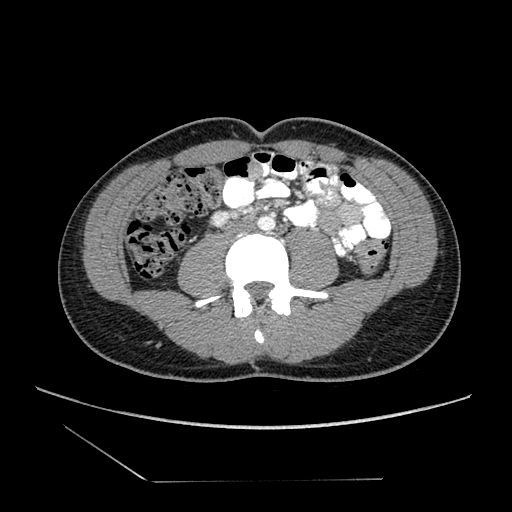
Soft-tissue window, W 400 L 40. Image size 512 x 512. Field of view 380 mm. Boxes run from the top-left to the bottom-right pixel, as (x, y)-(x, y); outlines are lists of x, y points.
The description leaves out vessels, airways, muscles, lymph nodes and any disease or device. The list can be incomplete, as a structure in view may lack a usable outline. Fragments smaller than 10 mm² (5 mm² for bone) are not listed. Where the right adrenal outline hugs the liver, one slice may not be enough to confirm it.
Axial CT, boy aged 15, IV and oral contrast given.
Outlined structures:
Large intestine: outline (198, 165) (216, 165) (221, 169) (220, 204) (206, 215) (187, 219) (184, 225) (188, 238) (182, 250) (160, 276) (143, 281) (134, 271) (126, 253) (124, 233) (128, 222) (138, 203) (168, 174) (179, 168); (353, 239)-(389, 276)
Duodenum: (211, 210)-(228, 225)
Small intestine: outline (261, 149) (327, 164) (347, 172) (382, 206) (391, 225) (390, 234) (362, 239) (354, 244) (347, 256) (340, 257) (324, 232) (293, 225) (285, 219) (282, 210) (301, 201) (295, 192) (287, 197) (226, 208) (222, 203) (225, 174) (221, 164)
Skeleton: (197, 297)-(214, 305); outline (258, 235) (282, 243) (287, 255) (287, 279) (292, 287) (323, 292) (326, 295) (324, 297) (294, 295) (289, 301) (289, 312) (285, 315) (272, 307) (269, 293) (273, 285) (269, 281) (258, 279) (244, 286) (249, 295) (250, 312) (242, 317) (236, 316) (233, 299) (234, 285) (226, 273) (226, 257) (235, 243); (254, 332)-(263, 341)
Outer skin contour: outline (220, 117) (241, 120) (260, 129) (290, 118) (319, 118) (336, 122) (387, 146) (429, 182) (451, 218) (461, 272) (457, 301) (449, 323) (422, 356) (390, 373) (353, 381) (327, 383) (246, 377) (196, 383) (151, 377) (126, 369) (95, 353) (78, 336) (66, 316) (58, 287) (60, 246) (78, 203) (104, 173) (139, 146) (183, 124)